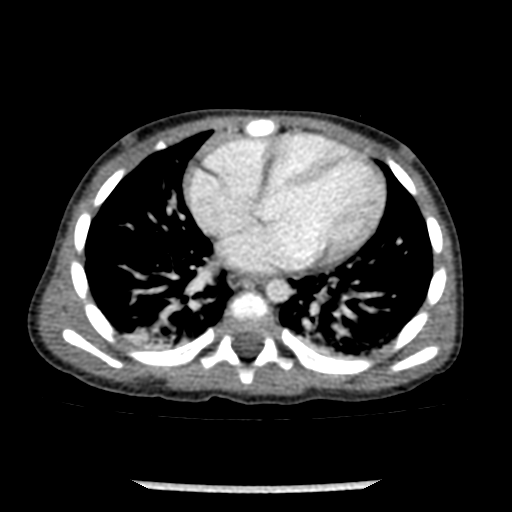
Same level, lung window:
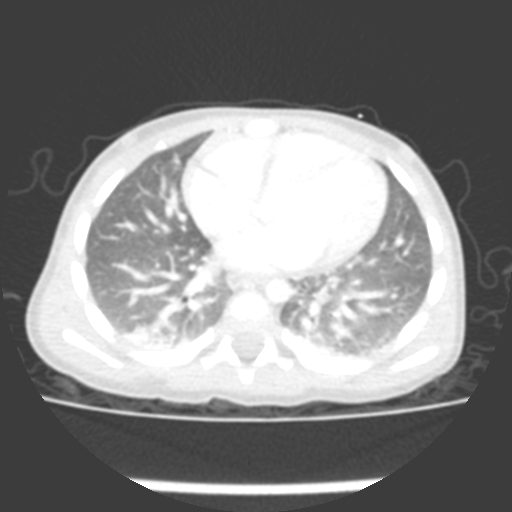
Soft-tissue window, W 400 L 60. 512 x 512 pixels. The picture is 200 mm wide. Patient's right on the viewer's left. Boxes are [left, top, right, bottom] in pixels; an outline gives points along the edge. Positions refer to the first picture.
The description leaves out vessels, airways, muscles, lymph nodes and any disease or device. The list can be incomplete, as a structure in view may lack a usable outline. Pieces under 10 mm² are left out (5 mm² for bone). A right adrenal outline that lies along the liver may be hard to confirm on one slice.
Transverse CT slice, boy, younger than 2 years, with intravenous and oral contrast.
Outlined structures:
Spinal canal: [236, 333, 260, 357]. The right lung is at outline 200,131 209,131 210,134 189,165 183,184 187,205 199,227 211,240 214,250 199,275 207,278 219,269 224,270 232,294 221,319 195,337 178,337 157,325 131,332 120,331 97,306 88,285 84,248 92,218 117,184 142,159; about 29.8 cm² on this slice. Left lung: outline 388,181 398,182 415,202 427,231 432,266 427,290 415,312 398,328 379,330 370,321 378,312 369,302 373,294 358,289 355,281 346,281 343,273 353,266 358,252 380,224 388,199; about 11.6 cm² on this slice. Heart at outline 286,133 323,136 366,157 383,177 385,193 381,213 365,240 354,251 331,263 295,272 264,271 234,265 220,255 196,220 190,199 192,179 200,163 223,144; about 33.1 cm² on this slice. Thymus: outline 219,132 224,135 223,140 209,151 196,164 191,173 188,185 188,201 186,201 184,192 184,179 188,167 195,154 202,145 212,136. Esophagus: [227, 271, 266, 288]. Skeleton: outline 66,329 75,332 98,350 112,359 118,361 121,364 121,366 114,367 91,352 67,341 63,336 63,332; [71, 262, 87, 298]; [74, 213, 89, 250]; [85, 304, 113, 341]; [94, 170, 123, 205]; outline 210,329 213,331 213,339 190,360 184,363 170,366 157,366 144,363 131,355 132,352 163,351 175,349 177,347 192,342; [201, 336, 238, 368]; [232, 293, 264, 317]; [240, 371, 252, 383]; [246, 119, 272, 136]; [255, 338, 291, 369]; outline 285,329 319,354 337,359 364,360 368,362 369,365 365,369 351,374 330,374 308,368 300,361 295,352 282,339 282,332; [389, 160, 416, 193]; [392, 346, 437, 370]; [395, 313, 427, 348]; [427, 217, 442, 252]; [428, 268, 446, 304]. Outer skin contour: outline 219,108 288,109 334,114 385,132 417,157 447,206 461,257 463,330 457,354 446,369 405,393 375,401 250,406 225,401 180,403 105,391 64,373 39,353 28,327 30,303 68,202 88,169 115,142 145,124 185,112.